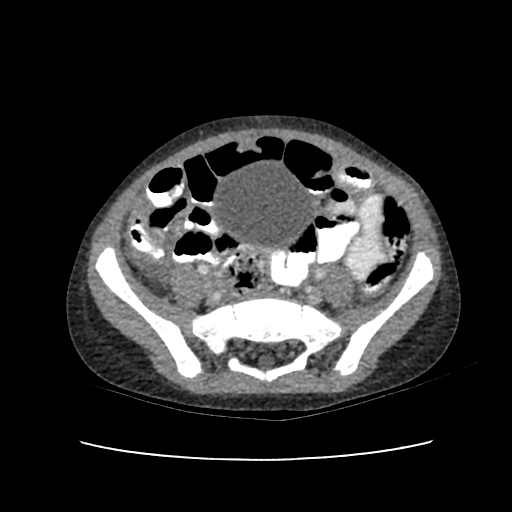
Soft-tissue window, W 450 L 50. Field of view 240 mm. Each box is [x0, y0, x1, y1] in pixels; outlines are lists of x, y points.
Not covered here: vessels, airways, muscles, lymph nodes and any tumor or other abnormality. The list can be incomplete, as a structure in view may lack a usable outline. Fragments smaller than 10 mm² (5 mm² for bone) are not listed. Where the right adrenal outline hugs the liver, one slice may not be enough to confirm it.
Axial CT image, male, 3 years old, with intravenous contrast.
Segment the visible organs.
Small intestine at outline 253,133 296,136 325,146 364,165 385,186 387,191 380,199 378,210 379,236 385,255 359,283 340,261 318,264 303,287 279,286 271,282 270,252 280,251 291,243 319,208 317,198 277,159 251,161 223,176 215,186 210,204 214,218 223,229 245,242 227,252 216,264 178,263 169,268 167,280 158,283 142,275 127,260 123,238 128,215 154,171 224,140. Urinary bladder: outline 266,160 282,163 317,204 304,226 279,249 260,247 234,234 218,220 213,208 214,195 224,178 251,163. The large intestine is at [216, 247, 269, 299]; outline 388,193 392,194 405,207 409,215 411,223 409,246 401,268 388,287 376,299 364,304 358,299 358,288 371,269 388,255 380,226 382,200. Skeleton: outline 107,247 113,249 120,271 138,299 150,311 179,328 186,345 200,364 201,370 193,377 186,377 178,371 176,361 158,333 142,315 113,292 104,282 95,265 98,257; outline 264,298 309,306 336,323 341,329 339,335 310,353 301,370 279,375 269,381 235,371 230,368 229,361 235,358 241,365 265,373 292,363 307,349 304,341 299,338 256,341 231,336 224,341 223,350 216,353 192,331 193,320 197,317 223,306; outline 419,252 423,252 429,258 433,271 432,278 403,303 374,333 364,348 356,368 351,373 341,374 335,367 347,348 350,338 360,326 380,314 395,299 401,291. The outer skin contour is at outline 236,116 296,116 336,126 402,169 426,194 447,238 459,285 459,316 455,331 443,354 427,371 397,387 320,409 246,412 181,405 134,393 103,380 80,357 68,327 66,298 76,255 95,215 124,178 169,140 198,125.